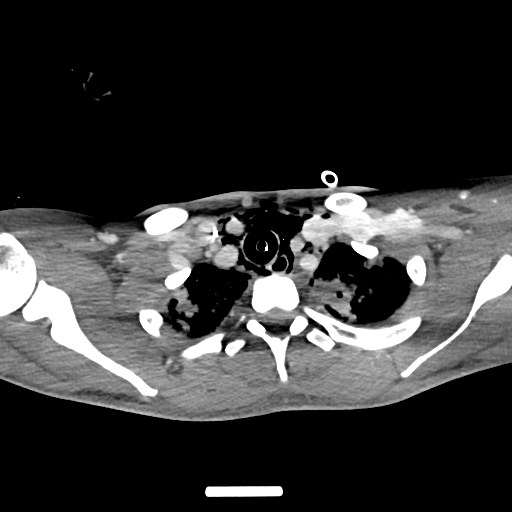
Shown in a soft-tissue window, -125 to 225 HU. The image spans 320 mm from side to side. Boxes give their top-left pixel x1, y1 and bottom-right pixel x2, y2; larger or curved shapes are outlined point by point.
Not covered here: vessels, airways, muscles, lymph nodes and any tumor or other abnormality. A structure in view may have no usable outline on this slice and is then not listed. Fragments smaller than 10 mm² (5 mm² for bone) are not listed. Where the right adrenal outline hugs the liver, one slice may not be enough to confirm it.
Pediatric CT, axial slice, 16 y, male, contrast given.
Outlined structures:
- Spinal canal: outline [274, 307, 283, 309, 288, 316, 288, 323, 286, 327, 280, 331, 271, 330, 268, 328, 264, 321, 264, 314]
- Right lung: outline [200, 264, 214, 266, 219, 270, 233, 269, 245, 274, 247, 275, 247, 285, 233, 301, 229, 310, 217, 325, 204, 333, 194, 335, 190, 330, 190, 321, 200, 309, 190, 295, 186, 281, 193, 269]; outline [264, 200, 271, 203, 271, 258, 265, 263, 257, 265, 259, 268, 262, 267, 263, 270, 259, 273, 253, 269, 247, 269, 240, 262, 241, 255, 246, 260, 248, 258, 244, 252, 244, 241, 248, 235, 246, 228, 247, 225, 241, 217, 247, 211, 259, 208, 261, 202]
- Left lung: outline [336, 242, 348, 245, 370, 265, 380, 263, 385, 258, 392, 258, 405, 268, 410, 280, 409, 291, 404, 301, 389, 316, 376, 322, 358, 323, 350, 304, 354, 291, 337, 277, 330, 279, 315, 277, 314, 273, 324, 253]
- Esophagus: x1=270 y1=256 x2=287 y2=273
- Skeleton: outline [2, 233, 10, 234, 21, 244, 33, 259, 36, 272, 34, 287, 30, 295, 19, 307, 4, 315, 1, 315, 0, 310, 0, 239]; outline [41, 280, 66, 294, 80, 330, 101, 354, 133, 372, 157, 392, 154, 395, 144, 395, 128, 380, 83, 354, 58, 343, 51, 336, 52, 323, 47, 316, 30, 321, 25, 319, 22, 310, 31, 299]; outline [141, 310, 155, 310, 161, 316, 162, 321, 158, 328, 159, 335, 152, 335, 146, 331, 142, 326, 139, 317]; outline [167, 208, 179, 208, 184, 210, 187, 214, 185, 221, 163, 234, 152, 235, 148, 233, 144, 225, 145, 221, 153, 214]; outline [186, 267, 190, 269, 190, 272, 184, 281, 172, 289, 168, 288, 165, 284, 166, 278, 169, 275]; outline [216, 334, 222, 334, 222, 337, 219, 341, 220, 349, 218, 351, 203, 353, 193, 358, 187, 358, 183, 355, 184, 351, 188, 348]; x1=225 y1=340 x2=243 y2=355; outline [251, 319, 254, 319, 260, 324, 264, 328, 265, 333, 268, 336, 272, 338, 278, 338, 281, 341, 286, 338, 288, 339, 285, 346, 285, 354, 283, 361, 283, 366, 287, 376, 287, 378, 284, 381, 280, 377, 280, 374, 277, 369, 276, 359, 269, 344, 261, 336, 252, 333, 248, 329, 247, 324]; outline [273, 274, 287, 277, 293, 282, 297, 292, 297, 304, 290, 310, 274, 306, 264, 312, 256, 311, 252, 305, 254, 284, 257, 280, 266, 278]; x1=290 y1=316 x2=307 y2=334; outline [306, 308, 355, 328, 387, 328, 414, 317, 418, 317, 420, 321, 416, 329, 408, 337, 391, 346, 374, 350, 333, 340, 333, 345, 326, 351, 310, 341, 307, 337, 314, 329, 328, 337, 330, 334, 322, 324, 305, 311] with a hole [333, 324, 340, 329, 353, 332, 356, 338, 348, 338, 340, 335, 332, 326]; outline [341, 192, 348, 192, 360, 196, 364, 199, 366, 203, 365, 207, 356, 213, 336, 212, 329, 209, 325, 204, 326, 200, 331, 195]; outline [353, 241, 373, 246, 377, 249, 378, 252, 371, 258, 362, 255, 352, 247, 351, 243]; outline [505, 255, 510, 256, 511, 262, 511, 280, 509, 288, 498, 296, 486, 300, 475, 311, 469, 323, 457, 335, 443, 347, 426, 358, 407, 376, 403, 376, 401, 373, 416, 359, 447, 340, 461, 327, 470, 314, 481, 283]; outline [415, 256, 421, 257, 425, 265, 425, 277, 423, 283, 420, 285, 414, 282, 408, 274, 406, 268, 407, 263]
- Outer skin contour: outline [504, 174, 511, 177, 511, 361, 508, 364, 449, 381, 388, 405, 281, 411, 223, 421, 181, 421, 130, 413, 44, 395, 1, 380, 0, 212, 3, 209, 56, 208, 120, 220, 159, 204, 241, 190, 272, 192, 292, 188, 332, 189, 336, 186, 398, 190]